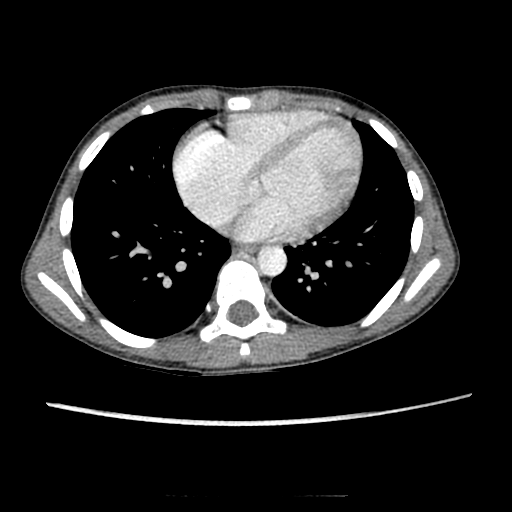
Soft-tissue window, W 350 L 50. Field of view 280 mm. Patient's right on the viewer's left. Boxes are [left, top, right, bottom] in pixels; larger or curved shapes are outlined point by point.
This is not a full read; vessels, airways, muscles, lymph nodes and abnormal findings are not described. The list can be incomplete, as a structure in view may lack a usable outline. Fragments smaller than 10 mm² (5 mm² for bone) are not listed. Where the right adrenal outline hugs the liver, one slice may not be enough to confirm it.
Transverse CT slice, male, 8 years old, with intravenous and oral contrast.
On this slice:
Right lung at outline 177,109 210,112 194,121 178,137 171,153 171,177 181,205 227,241 229,254 217,270 209,298 199,314 177,331 147,337 133,333 108,318 88,292 72,249 74,200 86,169 117,132 142,116 with a hole 112,229 120,232 121,240 109,233 with a hole 136,240 154,253 150,260 142,254 129,259 127,252 with a hole 179,259 184,259 188,266 178,273 173,265 with a hole 158,271 168,273 172,278 173,284 168,290 155,276. The heart is at outline 291,108 330,113 349,121 354,127 361,142 363,159 351,201 324,227 298,243 264,244 237,241 221,235 196,217 180,197 172,168 178,140 194,123 210,116. The spinal canal is at [227, 300, 256, 326]. The esophagus is at [233, 243, 258, 260]. The left lung is at outline 356,122 366,124 391,147 405,173 413,205 409,249 397,278 366,313 340,325 320,325 286,308 275,295 272,282 288,267 288,247 297,248 305,244 316,247 316,237 352,205 364,169 364,146 354,125 with a hole 375,219 378,221 373,228 362,234 363,229 with a hole 328,258 334,261 332,268 323,263 with a hole 308,260 320,273 314,282 302,274 301,263. Bones: outline 41,272 54,281 70,297 83,314 84,318 82,320 79,319 55,294 42,283 38,276 38,274; [59, 199, 72, 234]; outline 64,250 68,250 71,253 75,262 80,280 80,295 75,290 66,272 63,263; outline 104,133 108,135 104,143 91,161 85,167 81,168 79,164 84,152 94,140; outline 102,320 110,322 131,334 142,338 147,338 152,342 147,347 133,347 122,343 114,338 105,329 102,325; [142, 105, 152, 113]; outline 235,260 249,264 257,272 264,290 263,304 273,320 279,320 285,324 283,333 262,331 245,337 221,333 209,341 201,338 202,330 213,323 220,307 217,302 217,291 221,271 227,264 with a hole 238,299 246,299 251,302 260,314 258,318 243,327 231,323 225,316 229,305; [228, 97, 250, 109]; [240, 344, 249, 354]; outline 399,280 402,281 402,286 395,299 377,319 368,325 363,325 363,322 376,305; [370, 120, 396, 146]; outline 435,258 438,260 439,266 416,293 411,298 407,299 405,296 406,293 413,282 424,267; [408, 171, 422, 199]; [411, 217, 422, 251]. The skin surface is at outline 187,84 326,88 353,96 383,114 415,149 441,196 459,253 457,273 446,292 419,318 381,339 322,361 259,373 193,375 146,369 101,353 47,321 27,299 21,283 21,271 68,159 85,134 119,105 151,90.